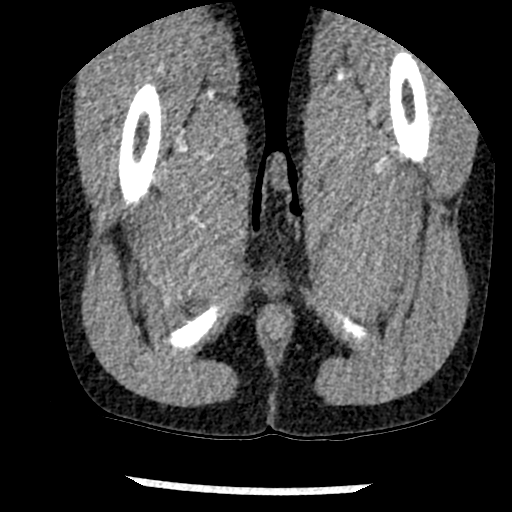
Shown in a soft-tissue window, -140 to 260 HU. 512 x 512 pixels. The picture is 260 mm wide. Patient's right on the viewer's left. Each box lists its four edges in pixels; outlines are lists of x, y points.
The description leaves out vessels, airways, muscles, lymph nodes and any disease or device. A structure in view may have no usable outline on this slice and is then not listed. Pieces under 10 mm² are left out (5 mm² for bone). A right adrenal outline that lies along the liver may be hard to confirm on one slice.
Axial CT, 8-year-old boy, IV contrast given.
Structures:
| Structure | Location |
|---|---|
| Right proximal femur | outline (146, 85) (153, 88) (158, 100) (157, 150) (151, 175) (143, 193) (137, 200) (128, 201) (122, 189) (119, 168) (122, 138) (131, 106) (138, 93) |
| Rectum | left=266, top=308, right=287, bottom=339 |
| Gonad (testis) | left=270, top=152, right=287, bottom=189 |
| Left proximal femur | outline (401, 52) (407, 54) (414, 62) (423, 88) (427, 146) (423, 155) (419, 158) (411, 157) (405, 152) (396, 136) (392, 119) (391, 76) (396, 57) |
| Other bones | outline (212, 306) (215, 306) (217, 308) (217, 315) (208, 330) (189, 347) (175, 347) (170, 341) (172, 333) (184, 326) (189, 321) (194, 320); left=343, top=318, right=364, bottom=338; left=393, top=146, right=404, bottom=154 |
| Outer skin contour | outline (215, 1) (228, 1) (239, 18) (259, 84) (267, 136) (273, 144) (279, 144) (284, 136) (290, 77) (302, 29) (307, 18) (318, 11) (363, 24) (415, 56) (455, 96) (481, 136) (494, 176) (491, 263) (483, 323) (475, 356) (463, 383) (449, 402) (429, 417) (392, 431) (370, 435) (306, 440) (266, 432) (241, 439) (209, 439) (159, 431) (120, 419) (98, 406) (82, 387) (66, 348) (59, 305) (56, 139) (62, 94) (90, 61) (122, 38) (162, 18) |